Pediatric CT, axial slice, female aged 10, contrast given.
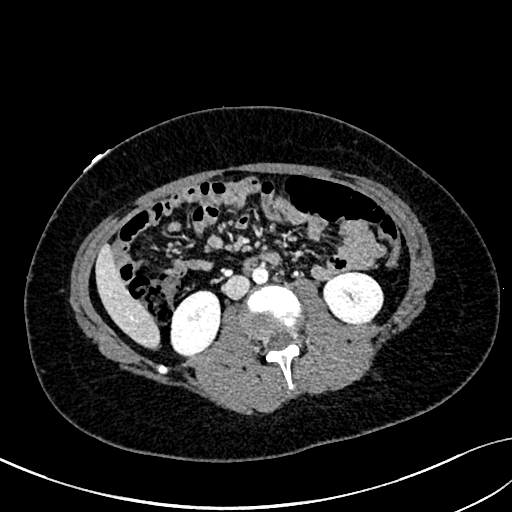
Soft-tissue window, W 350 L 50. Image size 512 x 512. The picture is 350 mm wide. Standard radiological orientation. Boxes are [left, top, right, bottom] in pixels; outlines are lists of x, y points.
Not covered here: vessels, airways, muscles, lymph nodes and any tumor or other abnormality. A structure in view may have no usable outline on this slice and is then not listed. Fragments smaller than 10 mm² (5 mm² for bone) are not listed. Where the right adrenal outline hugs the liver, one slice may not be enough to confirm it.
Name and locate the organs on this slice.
Liver: outline 104,244 109,247 111,263 122,287 148,314 159,332 159,343 154,349 141,345 118,326 100,299 95,266 100,248
Small intestine: outline 248,174 256,174 260,178 270,176 275,182 275,189 296,213 324,222 326,227 318,239 313,240 306,235 303,223 278,223 266,217 257,195 249,197 242,207 221,205 215,224 205,221 198,236 190,222 190,214 197,206 185,202 169,217 141,231 132,241 128,255 135,261 140,260 141,264 123,284 114,265 111,243 127,221 151,203 176,191 208,180 234,181; [167, 220, 180, 232]; outline 181,260 208,260 213,262 213,266 210,269 189,268 182,276 175,276 167,271 177,261; [235, 212, 248, 229]; outline 269,250 275,250 278,252 279,257 276,265 272,266 267,260 260,259 248,274 245,274 241,271 241,262 244,258 256,256; outline 360,221 365,222 377,242 385,246 387,251 376,258 367,269 341,270 324,280 314,277 311,274 312,268 315,266 324,267 327,264 329,256 336,250 336,247 340,243 340,225 347,222
Large intestine: outline 161,273 165,273 181,280 184,285 173,300 173,309 169,321 165,325 160,325 128,290 129,282 137,274 145,274 151,278 155,278; outline 293,174 345,184 377,202 395,221 399,230 401,248 396,268 390,269 385,265 390,245 378,237 378,227 373,222 353,219 335,223 298,211 290,202 283,186 285,179
Right kidney: outline 204,290 212,292 219,302 220,319 217,333 211,343 198,353 190,356 180,355 171,344 170,332 174,311 185,298 195,292
Left kidney: outline 344,272 367,274 382,289 383,303 376,315 366,323 347,323 336,317 326,303 323,294 326,282
Bones: outline 267,286 278,286 285,288 289,290 297,299 299,303 298,314 292,316 294,322 290,326 286,325 282,319 276,317 268,309 263,311 253,311 248,305 250,296 254,292 259,291; outline 292,344 298,347 299,352 291,359 289,363 292,384 292,387 290,388 288,386 288,383 280,365 275,361 269,362 266,359 266,356 270,351 279,351 285,349
Skin surface: outline 226,106 281,106 342,120 394,148 438,182 461,206 493,261 499,286 499,317 495,339 485,360 452,396 420,415 364,435 272,459 229,463 184,461 125,451 83,432 55,408 36,375 24,317 28,271 52,213 85,168 105,151 171,118